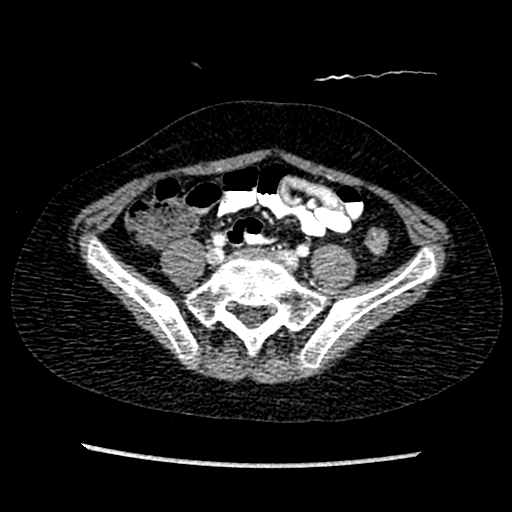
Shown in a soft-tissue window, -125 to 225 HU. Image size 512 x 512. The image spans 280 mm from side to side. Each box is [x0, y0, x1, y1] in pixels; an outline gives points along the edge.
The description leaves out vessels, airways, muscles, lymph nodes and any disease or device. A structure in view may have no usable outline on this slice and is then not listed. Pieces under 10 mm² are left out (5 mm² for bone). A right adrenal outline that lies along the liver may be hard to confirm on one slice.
Pediatric CT, axial slice, male, 10 years old, with intravenous contrast.
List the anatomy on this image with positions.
Small intestine: outline 276,161 293,174 330,189 340,184 355,188 363,199 362,212 346,231 326,229 323,235 307,235 295,213 278,217 267,207 255,205 218,217 217,203 200,214 182,201 185,193 199,182 215,182 222,174 243,166 260,168; [223, 215, 279, 246]. Large intestine: outline 169,176 173,176 181,182 182,190 178,196 179,201 199,218 199,224 194,232 181,236 163,247 142,247 137,242 135,235 126,227 126,209 136,199 151,200 155,183; [364, 226, 388, 255]. Bones: outline 94,238 103,245 110,257 132,277 172,300 195,340 197,345 195,353 185,360 181,359 183,356 177,355 168,335 152,315 88,260 88,245; outline 240,256 251,261 269,259 273,267 325,298 321,309 303,327 292,330 282,324 262,341 253,357 247,353 245,342 223,322 216,320 207,325 183,305 186,294 201,287 224,264 with a hole 234,299 250,306 274,304 278,311 259,327 248,329 224,308 229,300; outline 424,248 431,248 433,251 435,264 433,275 362,314 335,339 314,369 302,365 299,357 300,350 325,321 336,302 367,294 380,288 397,277. The skin surface is at outline 236,100 316,104 351,115 400,146 467,205 489,246 502,300 501,322 493,347 469,376 429,399 373,417 329,423 265,423 194,417 126,404 64,381 33,356 14,322 12,279 24,242 51,198 76,176 124,152 185,114.